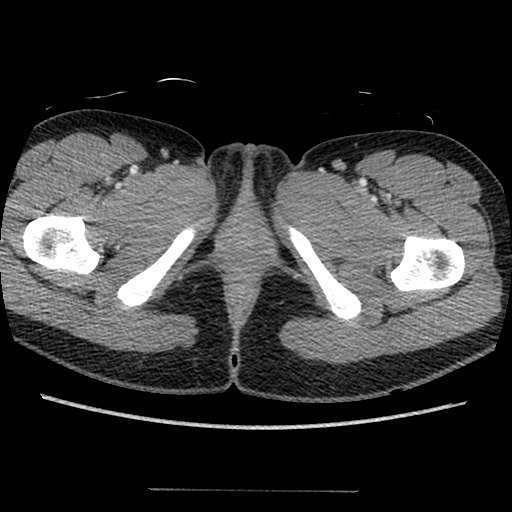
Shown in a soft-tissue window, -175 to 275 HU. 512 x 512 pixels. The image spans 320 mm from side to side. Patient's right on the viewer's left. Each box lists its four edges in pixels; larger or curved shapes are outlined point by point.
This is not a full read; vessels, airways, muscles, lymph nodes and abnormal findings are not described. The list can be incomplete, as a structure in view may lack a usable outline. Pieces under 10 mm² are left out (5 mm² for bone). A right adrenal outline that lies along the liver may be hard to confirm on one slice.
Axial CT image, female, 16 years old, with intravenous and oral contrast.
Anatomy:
| Organ or tissue | Where |
|---|---|
| Upper right femur | outline (70, 217) (78, 217) (82, 220) (83, 237) (88, 246) (98, 255) (97, 263) (86, 274) (40, 263) (31, 258) (24, 244) (25, 230) (32, 221) (40, 218) |
| Rectum | outline (235, 279) (248, 280) (253, 285) (253, 295) (250, 301) (246, 306) (240, 309) (234, 307) (230, 300) (230, 284) |
| Upper left femur | outline (410, 237) (429, 240) (447, 239) (455, 243) (463, 254) (463, 270) (459, 279) (450, 285) (440, 287) (409, 290) (399, 288) (392, 278) (392, 273) (402, 262) (405, 254) (404, 245) |
| Remaining bones | outline (188, 228) (194, 230) (193, 237) (156, 284) (151, 291) (151, 294) (140, 304) (127, 306) (118, 297) (118, 290) (133, 277) (153, 264) (168, 249) (176, 237); outline (291, 227) (301, 233) (309, 241) (312, 249) (324, 267) (360, 302) (360, 311) (355, 316) (344, 319) (339, 317) (331, 309) (331, 305) (322, 288) (291, 239) (289, 230) |
| Body surface (skin) | outline (85, 107) (170, 124) (206, 148) (231, 143) (265, 144) (292, 157) (298, 157) (333, 138) (386, 130) (427, 130) (456, 140) (496, 178) (510, 214) (510, 297) (494, 345) (480, 358) (421, 385) (381, 397) (335, 403) (284, 401) (237, 390) (190, 395) (141, 391) (94, 379) (27, 348) (15, 337) (1, 298) (1, 213) (18, 161) (36, 127) (54, 114) |